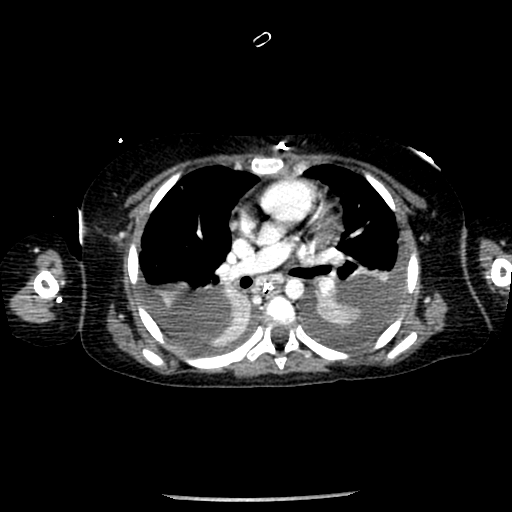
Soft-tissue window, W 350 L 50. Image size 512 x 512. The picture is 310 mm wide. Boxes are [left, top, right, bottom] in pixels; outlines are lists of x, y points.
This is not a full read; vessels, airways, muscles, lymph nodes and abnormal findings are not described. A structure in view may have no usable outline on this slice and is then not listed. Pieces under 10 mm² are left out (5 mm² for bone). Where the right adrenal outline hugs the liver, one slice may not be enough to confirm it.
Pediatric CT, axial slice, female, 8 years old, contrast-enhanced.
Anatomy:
- Right lung: outline 211,166 247,172 256,178 229,213 229,250 203,285 194,285 183,279 150,282 142,270 140,253 142,236 152,213 185,176 with a hole 198,225 202,230 202,239 195,233
- Esophagus: [259, 277, 273, 295]
- Spinal canal: [270, 326, 288, 343]
- Left lung: outline 326,164 348,169 361,176 392,212 397,229 397,249 391,267 370,267 340,248 345,231 340,198 327,184 306,174 310,168
- Skeleton: [33, 270, 58, 298]; [127, 246, 138, 282]; outline 140,308 145,311 156,324 161,334 163,341 162,342 157,340 144,325 139,314; [143, 349, 162, 364]; outline 176,175 178,175 178,177 175,182 151,210 150,204 157,191 168,180; outline 270,325 270,341 275,350 274,353 264,351 253,360 249,359 245,355 238,361 233,361 225,366 221,366 218,368 200,368 192,365 188,361 206,357 220,356 229,353 244,344 254,334 258,327 262,329 263,333; [252, 158, 282, 173]; [269, 297, 294, 322]; [275, 357, 286, 368]; outline 298,326 300,326 304,333 314,341 327,348 341,352 345,354 346,357 338,359 326,359 306,345 297,336 295,337 298,343 297,347 287,352 285,350 285,347 289,339 290,331 292,330 295,335; outline 368,175 385,188 393,200 393,208 386,202 371,184 366,177; outline 398,320 400,323 397,331 384,345 377,348 376,344 380,336 393,323; outline 413,332 416,334 415,340 409,346 397,353 393,357 388,357 389,353; [407, 256, 418, 291]; [491, 258, 511, 286]
- Outer skin contour: outline 337,130 374,134 414,148 438,167 469,216 495,218 510,226 510,299 497,330 475,351 399,375 374,379 293,387 176,387 143,381 108,369 76,342 34,345 21,339 12,329 1,298 1,257 17,242 37,232 51,232 72,243 77,235 80,204 88,187 125,150 152,138 183,132 289,135